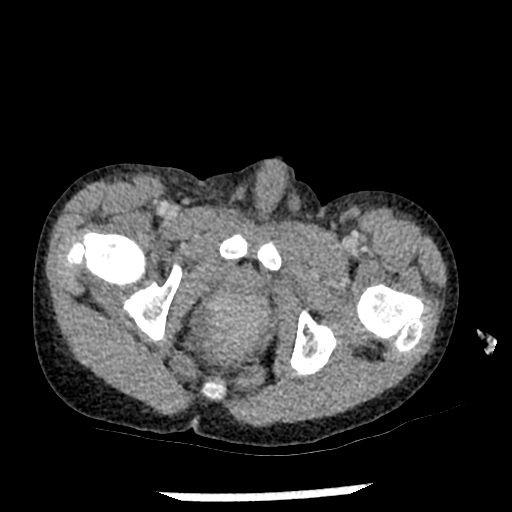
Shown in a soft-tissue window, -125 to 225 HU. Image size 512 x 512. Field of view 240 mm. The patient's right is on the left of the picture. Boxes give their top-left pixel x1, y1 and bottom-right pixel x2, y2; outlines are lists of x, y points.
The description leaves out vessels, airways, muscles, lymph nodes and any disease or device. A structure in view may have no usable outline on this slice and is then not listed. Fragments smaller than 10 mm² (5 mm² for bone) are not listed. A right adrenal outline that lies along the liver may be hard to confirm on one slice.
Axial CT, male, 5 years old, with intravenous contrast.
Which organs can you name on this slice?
Upper right femur, rectum, prostate gland and upper left femur.
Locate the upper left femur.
Outline [378, 286, 411, 296, 422, 305, 422, 311, 417, 318, 421, 324, 418, 338, 407, 348, 402, 349, 397, 345, 403, 329, 401, 327, 389, 336, 381, 336, 366, 327, 358, 315, 358, 304, 364, 293, 368, 289]; area 6.1 cm².
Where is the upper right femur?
Outline [89, 234, 115, 235, 130, 240, 139, 248, 143, 256, 144, 266, 141, 273, 130, 281, 119, 282, 103, 278, 94, 272, 88, 265, 84, 253, 79, 261, 70, 261, 68, 258, 73, 245, 77, 242, 82, 244, 85, 236]; area 5.6 cm².
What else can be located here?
- Rectum: outline [222, 291, 248, 292, 262, 296, 267, 301, 270, 312, 265, 334, 255, 349, 243, 360, 230, 365, 214, 365, 207, 362, 199, 347, 200, 325, 206, 305, 214, 294]; area 9.4 cm²
- Prostate gland: outline [241, 265, 251, 267, 259, 273, 261, 279, 260, 284, 256, 289, 236, 289, 228, 284, 226, 276, 229, 270]; area 1.6 cm²
- Remaining bones: outline [175, 265, 181, 270, 180, 281, 165, 317, 164, 333, 160, 339, 155, 340, 141, 329, 129, 312, 124, 308, 124, 303, 136, 292, 145, 289, 153, 283, 161, 287, 166, 282]; x1=206 y1=384 x2=221 y2=387; outline [235, 235, 239, 235, 246, 242, 246, 252, 239, 257, 226, 258, 219, 251, 220, 245, 225, 240]; x1=258 y1=243 x2=281 y2=269; outline [303, 311, 305, 311, 316, 324, 327, 327, 336, 341, 327, 361, 313, 373, 307, 374, 298, 373, 297, 370, 292, 367, 290, 361, 296, 342, 299, 317]
- Body surface (skin): outline [268, 158, 285, 162, 320, 196, 331, 198, 365, 190, 390, 192, 419, 205, 438, 224, 455, 260, 458, 302, 445, 351, 423, 385, 399, 407, 373, 422, 322, 441, 284, 448, 233, 445, 187, 433, 151, 433, 99, 421, 69, 406, 44, 375, 36, 352, 32, 319, 32, 286, 38, 241, 46, 218, 59, 197, 83, 175, 113, 164, 149, 164, 197, 175, 213, 175]